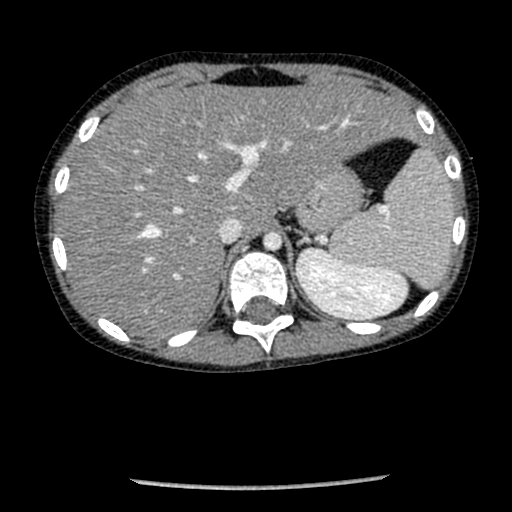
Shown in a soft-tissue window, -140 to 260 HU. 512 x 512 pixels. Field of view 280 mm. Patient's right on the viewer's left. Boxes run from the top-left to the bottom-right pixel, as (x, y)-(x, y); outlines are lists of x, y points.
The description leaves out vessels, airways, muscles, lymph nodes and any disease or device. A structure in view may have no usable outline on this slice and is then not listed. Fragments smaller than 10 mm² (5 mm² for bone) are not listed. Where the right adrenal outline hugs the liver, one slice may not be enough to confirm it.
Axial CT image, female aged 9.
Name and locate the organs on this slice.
Spinal canal: outline (259, 297) (263, 297) (270, 300) (275, 307) (275, 311) (269, 320) (257, 323) (250, 320) (246, 316) (245, 308) (246, 305) (252, 299)
Liver: outline (202, 84) (349, 84) (368, 88) (401, 103) (441, 154) (406, 138) (384, 139) (326, 170) (293, 204) (277, 207) (265, 224) (249, 234) (241, 234) (238, 220) (225, 218) (219, 224) (221, 252) (217, 292) (203, 317) (166, 333) (132, 331) (94, 306) (72, 277) (62, 230) (66, 187) (86, 144) (115, 110) (137, 98)
Spleen: outline (418, 148) (430, 150) (438, 159) (453, 204) (448, 265) (439, 283) (429, 289) (393, 268) (345, 261) (335, 256) (329, 247) (334, 230) (352, 217) (366, 210) (388, 216) (392, 213) (385, 191)
Stomach: outline (338, 166) (350, 168) (361, 180) (363, 185) (362, 203) (355, 213) (336, 225) (323, 231) (308, 231) (298, 221) (296, 214) (298, 203) (325, 173)
Right adrenal gland: (220, 251)-(225, 280)
Left adrenal gland: (293, 229)-(312, 246)
Left kidney: outline (309, 247) (320, 248) (353, 266) (398, 272) (408, 285) (404, 301) (393, 311) (373, 319) (349, 319) (325, 312) (310, 300) (296, 274) (298, 255)
Bones: (53, 238)-(66, 269); (55, 167)-(69, 192); (79, 117)-(98, 141); outline (100, 318) (103, 318) (119, 327) (127, 336) (128, 340) (120, 340) (106, 332) (101, 328) (98, 323) (98, 320); (168, 330)-(195, 346); outline (255, 252) (271, 256) (280, 264) (287, 287) (285, 301) (282, 304) (277, 303) (266, 295) (253, 295) (237, 312) (231, 298) (231, 274) (239, 260); outline (282, 315) (290, 315) (293, 321) (289, 325) (279, 329) (274, 334) (269, 350) (267, 351) (254, 336) (249, 334) (240, 334) (235, 332) (233, 329) (233, 325) (237, 320) (246, 321) (254, 325) (264, 326) (271, 323) (277, 317); (347, 322)-(380, 334); (414, 292)-(437, 316); (416, 110)-(433, 133); (444, 156)-(460, 178); (452, 217)-(464, 243)
Skin surface: outline (181, 51) (353, 54) (389, 66) (434, 101) (456, 129) (469, 153) (479, 196) (477, 239) (469, 273) (457, 301) (440, 323) (415, 339) (364, 355) (237, 373) (185, 371) (133, 361) (95, 346) (74, 330) (56, 302) (38, 252) (34, 198) (40, 171) (66, 123) (103, 84) (145, 60)